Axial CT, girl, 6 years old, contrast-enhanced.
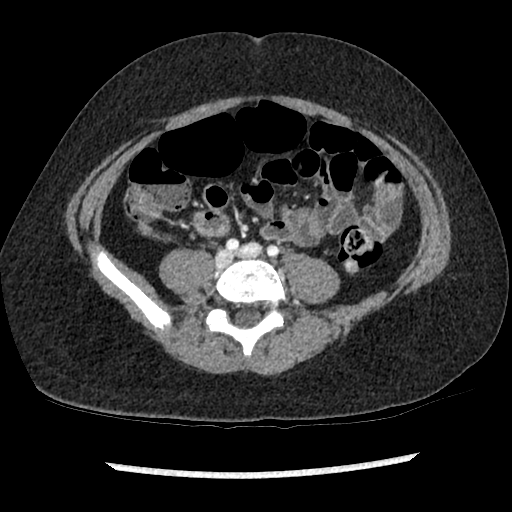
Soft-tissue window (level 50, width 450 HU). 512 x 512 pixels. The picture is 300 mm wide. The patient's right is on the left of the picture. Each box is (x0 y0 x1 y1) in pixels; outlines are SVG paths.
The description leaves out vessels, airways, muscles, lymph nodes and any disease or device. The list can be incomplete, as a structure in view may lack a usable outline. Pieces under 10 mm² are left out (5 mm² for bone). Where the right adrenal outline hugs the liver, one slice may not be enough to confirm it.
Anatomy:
[{"structure": "large intestine", "location": ["outline M258 98L275 100L302 113L308 124L303 141L278 155L248 151L238 168L223 177L185 174L192 187L186 206L179 211H164L151 222L176 236L179 242L169 245L138 235L122 205L127 168L132 157L146 146L157 149L158 137L168 130Z", "(335 224 383 273)"], "area": "46.8 cm²"},
{"structure": "small intestine", "location": ["(192 182 231 237)", "outline M318 119L361 132L382 148L400 169L406 182L401 222L396 232L385 241L377 239L356 220L335 234H325L317 245L311 247H298L260 236L263 219L247 207L239 195V188L245 182L254 184L258 181L259 169L266 160L292 156L303 148L311 123Z"], "area": "54.2 cm²"},
{"structure": "bones", "location": ["outline M101 252L106 255L122 274L137 286L158 307L167 313L169 316L168 324H165L163 328L154 326L136 303L100 270L97 264V257Z", "outline M214 309L223 310L226 314L225 317L228 323L239 329H250L256 326L274 310L282 317L283 324L276 326L262 334L253 345L251 353L249 355H245L243 352L242 344L233 336L222 331L210 330L209 326L206 323V318L208 314Z", "(217 259 284 304)"]},
{"structure": "skin surface", "location": ["outline M213 32L252 35L300 32L358 46L394 67L414 84L456 137L497 219L510 259V297L499 329L486 352L434 395L409 405L354 417L226 423L113 417L81 411L54 401L33 380L1 298V241L63 135L109 79L160 46Z"]}]